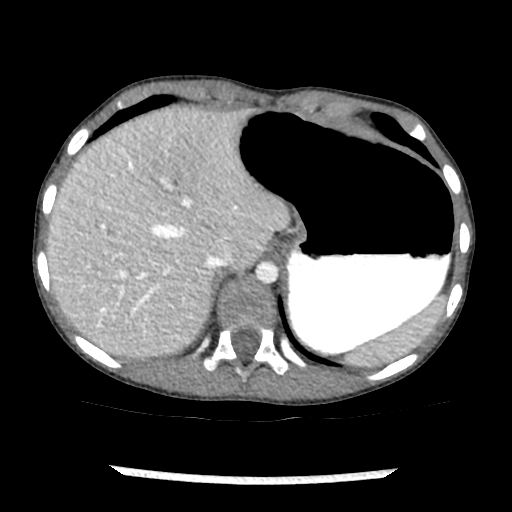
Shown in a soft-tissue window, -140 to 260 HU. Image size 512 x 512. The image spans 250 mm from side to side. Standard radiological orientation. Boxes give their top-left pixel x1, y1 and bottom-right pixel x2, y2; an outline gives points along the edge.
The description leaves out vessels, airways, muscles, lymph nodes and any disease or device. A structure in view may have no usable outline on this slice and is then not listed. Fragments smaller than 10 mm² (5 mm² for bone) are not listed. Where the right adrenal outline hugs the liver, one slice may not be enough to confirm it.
Axial CT, 6-year-old male, contrast-enhanced.
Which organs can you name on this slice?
Spinal canal, right lung, liver, spleen and stomach.
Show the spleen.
Outline [442, 294, 445, 296, 445, 305, 438, 320, 429, 333, 407, 353, 380, 365, 358, 365, 345, 361, 345, 354, 409, 322].
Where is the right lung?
Outline [153, 96, 164, 96, 168, 98, 168, 101, 157, 107, 152, 107, 140, 113, 136, 113, 112, 125, 108, 129, 102, 132, 100, 131, 101, 128, 115, 114, 122, 110, 127, 110].
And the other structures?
- Spinal canal: x1=232 y1=326 x2=260 y2=357
- Liver: outline [174, 107, 215, 112, 255, 108, 235, 129, 237, 161, 253, 183, 286, 207, 290, 221, 285, 228, 272, 233, 250, 266, 215, 269, 207, 315, 184, 347, 159, 356, 127, 357, 94, 343, 61, 308, 48, 267, 50, 220, 66, 177, 91, 146, 124, 124]
- Stomach: outline [264, 109, 294, 112, 397, 147, 423, 161, 441, 176, 454, 205, 454, 243, 445, 279, 433, 300, 420, 312, 390, 331, 339, 353, 319, 354, 298, 340, 287, 313, 285, 253, 288, 245, 300, 235, 301, 225, 287, 204, 247, 174, 236, 148, 240, 123, 250, 114]
- Bones: x1=37 y1=252 x2=49 y2=289; x1=43 y1=185 x2=56 y2=213; x1=68 y1=129 x2=87 y2=154; outline [77, 336, 83, 338, 104, 351, 114, 361, 118, 363, 119, 366, 110, 367, 86, 353, 78, 345, 75, 339]; outline [226, 330, 229, 331, 230, 342, 236, 356, 231, 359, 220, 358, 216, 361, 212, 369, 207, 369, 204, 365, 204, 361, 212, 358, 218, 347, 220, 334]; outline [262, 329, 270, 330, 273, 334, 273, 347, 279, 356, 287, 364, 287, 369, 283, 373, 276, 372, 267, 361, 258, 361, 254, 357, 261, 343]; x1=282 y1=340 x2=304 y2=366; outline [412, 354, 414, 354, 416, 358, 410, 365, 402, 370, 380, 379, 371, 379, 369, 377, 381, 371, 391, 363]; x1=410 y1=125 x2=425 y2=139; x1=443 y1=165 x2=460 y2=193; x1=446 y1=284 x2=462 y2=315; x1=459 y1=223 x2=469 y2=252
- Skin surface: outline [172, 75, 219, 76, 273, 89, 326, 87, 356, 92, 402, 106, 429, 126, 463, 179, 471, 207, 474, 240, 467, 291, 459, 315, 442, 343, 425, 362, 401, 379, 362, 395, 320, 405, 290, 406, 249, 401, 196, 401, 160, 395, 103, 373, 70, 348, 50, 321, 34, 279, 34, 218, 42, 182, 68, 136, 109, 98, 136, 82]